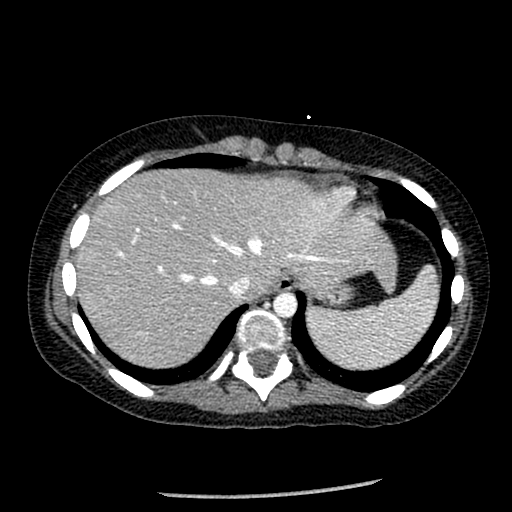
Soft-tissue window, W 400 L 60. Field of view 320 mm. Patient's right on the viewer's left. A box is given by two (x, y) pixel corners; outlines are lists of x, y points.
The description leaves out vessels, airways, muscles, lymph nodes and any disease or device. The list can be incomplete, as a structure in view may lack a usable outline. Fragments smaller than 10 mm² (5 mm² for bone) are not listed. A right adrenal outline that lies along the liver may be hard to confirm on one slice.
CT, axial slice, female, 12 years old, IV and oral contrast given.
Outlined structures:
The liver is at outline (162, 168) (208, 168) (246, 177) (292, 176) (304, 181) (346, 210) (374, 221) (383, 229) (397, 257) (394, 291) (388, 293) (370, 270) (317, 291) (309, 290) (286, 273) (262, 296) (241, 303) (228, 312) (205, 344) (189, 359) (166, 367) (146, 367) (127, 361) (107, 346) (82, 307) (75, 278) (76, 254) (102, 200) (124, 180) (141, 172); 159.5 cm². Right lung: (95, 338)-(108, 354); (124, 364)-(138, 372); (137, 370)-(175, 382); (166, 154)-(239, 167); outline (238, 309) (240, 309) (241, 312) (235, 322) (235, 328) (233, 333) (224, 348) (213, 362) (200, 373) (192, 374) (189, 369) (186, 373) (184, 373) (182, 369) (194, 361) (206, 349) (221, 324) (234, 311); 9.1 cm². The spinal canal is at (248, 348)-(278, 374). The esophagus is at outline (286, 275) (293, 278) (297, 283) (298, 287) (295, 289) (273, 292) (272, 289); 1.1 cm². Left lung: outline (300, 294) (302, 295) (304, 300) (303, 326) (305, 332) (313, 348) (329, 365) (327, 367) (320, 369) (314, 368) (308, 362) (303, 353) (294, 342) (292, 337) (292, 324) (294, 321) (294, 317) (301, 305) (299, 298); outline (374, 180) (385, 180) (400, 186) (431, 211) (439, 227) (443, 246) (449, 255) (453, 275) (449, 284) (449, 315) (425, 358) (415, 370) (394, 383) (377, 389) (364, 390) (352, 387) (345, 379) (345, 374) (384, 370) (409, 355) (422, 341) (436, 319) (444, 279) (442, 259) (433, 241) (421, 228) (405, 217) (387, 213) (385, 192); 20.0 cm². Spleen at outline (428, 264) (434, 267) (439, 281) (437, 305) (429, 325) (404, 355) (384, 366) (354, 370) (340, 367) (320, 353) (306, 326) (306, 313) (310, 308) (354, 310) (375, 305) (399, 295); 30.2 cm². Stomach: (317, 281)-(357, 306); 2.8 cm². Heart at outline (344, 184) (355, 186) (359, 190) (361, 198) (365, 202) (376, 203) (380, 207) (382, 219) (378, 221) (363, 213) (348, 209) (319, 189) (325, 186); 4.2 cm². Bones: (61, 262)-(75, 295); (69, 214)-(89, 247); outline (74, 313) (80, 317) (85, 325) (94, 349) (93, 353) (85, 346) (74, 329) (72, 322) (72, 315); outline (140, 160) (143, 161) (143, 163) (131, 175) (117, 184) (108, 192) (103, 194) (99, 193) (104, 183) (116, 172); outline (110, 369) (115, 369) (133, 378) (151, 390) (152, 394) (150, 396) (136, 395) (120, 385) (110, 375); (210, 352)-(232, 380); outline (244, 350) (247, 351) (245, 355) (248, 363) (252, 367) (253, 375) (257, 378) (266, 378) (271, 376) (276, 368) (280, 358) (279, 357) (282, 354) (285, 354) (287, 356) (288, 360) (292, 365) (289, 374) (280, 380) (269, 391) (264, 400) (260, 398) (258, 393) (247, 382) (237, 377) (232, 370) (232, 368) (238, 361) (240, 353); (238, 310)-(284, 348); outline (396, 385) (402, 385) (404, 387) (403, 391) (397, 397) (386, 403) (372, 404) (366, 399) (370, 394) (376, 391); outline (402, 179) (413, 182) (422, 188) (432, 198) (435, 206) (431, 207) (419, 199) (403, 185) (401, 182); outline (448, 326) (452, 329) (449, 341) (438, 355) (429, 361) (428, 360) (431, 356) (436, 341); (442, 228)-(458, 256); (451, 275)-(464, 303). The skin surface is at outline (197, 114) (318, 124) (373, 134) (417, 154) (460, 191) (477, 219) (487, 249) (489, 295) (483, 326) (471, 359) (454, 387) (435, 406) (414, 419) (382, 427) (296, 425) (272, 429) (217, 429) (169, 425) (136, 417) (110, 405) (61, 376) (44, 360) (30, 330) (27, 284) (34, 236) (54, 191) (76, 164) (114, 136) (157, 120).